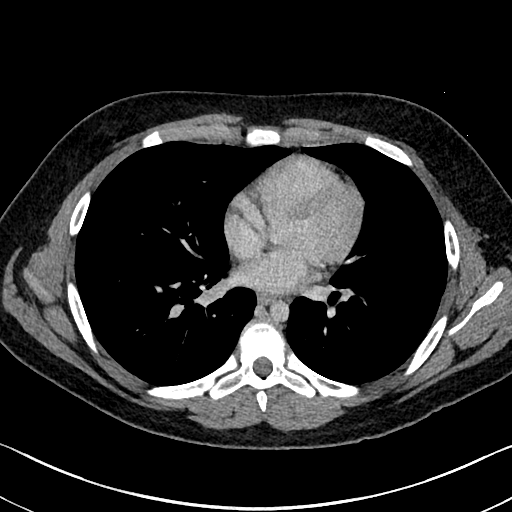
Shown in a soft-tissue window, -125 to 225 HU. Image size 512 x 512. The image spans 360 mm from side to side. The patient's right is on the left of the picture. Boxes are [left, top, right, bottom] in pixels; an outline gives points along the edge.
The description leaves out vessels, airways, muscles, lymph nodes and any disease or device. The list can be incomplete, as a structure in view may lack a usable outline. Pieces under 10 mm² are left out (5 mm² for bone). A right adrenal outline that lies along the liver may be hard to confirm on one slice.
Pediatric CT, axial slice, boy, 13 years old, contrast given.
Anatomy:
Right lung at outline 168,142 235,148 271,146 273,161 227,202 222,221 227,248 223,274 211,284 201,281 197,286 200,293 191,299 203,307 207,318 206,309 212,303 234,288 247,288 255,295 251,316 241,328 231,352 218,367 191,381 159,385 125,368 96,336 78,290 76,241 92,197 104,179 139,150 with a hole 178,237 185,237 190,246 207,260 195,258 with a hole 175,281 182,282 177,290 167,287 168,283 with a hole 154,283 164,288 162,294 155,292 with a hole 178,295 182,296 179,301 185,304 186,309 177,318 165,322. The heart is at outline 292,154 305,154 341,169 358,189 363,210 355,240 330,278 294,295 281,296 237,281 231,266 225,217 231,202 242,189 269,167. Spinal canal at outline 260,357 268,359 271,362 272,366 270,372 264,376 257,374 253,370 254,362. Esophagus at [259, 294, 273, 305]. Left lung at outline 335,144 366,146 406,166 415,175 437,209 447,263 439,304 421,340 394,369 358,383 331,379 315,371 294,352 288,341 290,307 297,298 323,303 328,320 336,315 336,308 341,302 347,302 353,296 369,307 366,299 352,287 337,287 331,282 342,267 365,262 363,258 370,254 368,251 353,253 366,216 366,200 356,182 339,165 306,152 309,148 with a hole 325,324 328,334 324,337 321,331. Bones: outline 69,285 73,286 81,302 83,311 90,328 91,338 95,348 94,350 84,338 74,319 68,299; outline 86,194 88,194 89,196 89,201 81,226 77,232 71,233 71,216 78,202; [144, 132, 161, 146]; outline 255,324 267,324 279,334 283,342 283,367 299,376 314,390 311,397 298,393 282,383 261,389 247,383 216,399 210,395 209,389 204,390 200,395 183,398 165,398 149,392 154,388 179,386 199,380 223,366 233,356 235,367 217,375 213,379 213,384 217,384 241,367 241,338 247,329 with a hole 261,355 267,357 273,365 272,372 264,380 251,368 253,361; outline 254,130 269,130 275,132 279,139 276,142 261,142 254,144 248,140 248,135; [256, 391, 266, 410]; outline 292,354 313,372 334,382 352,386 355,388 356,392 352,395 342,397 334,395 323,395 306,376 288,366 289,357; outline 369,137 387,143 399,149 407,156 410,163 404,163 367,144 366,140; outline 444,317 445,325 437,343 423,362 413,371 407,373 418,348 432,328 438,321; outline 447,222 452,226 458,242 459,257 455,267 448,260 446,253 445,226; outline 497,282 501,282 502,288 495,299 490,303 483,305 477,309 460,328 453,333 450,333 450,330 462,322 470,313 473,304. The skin surface is at outline 164,90 258,95 366,92 413,102 448,122 473,147 511,197 511,374 412,425 381,437 311,449 230,449 179,441 128,425 19,361 0,344 1,212 54,145 85,117 116,100.